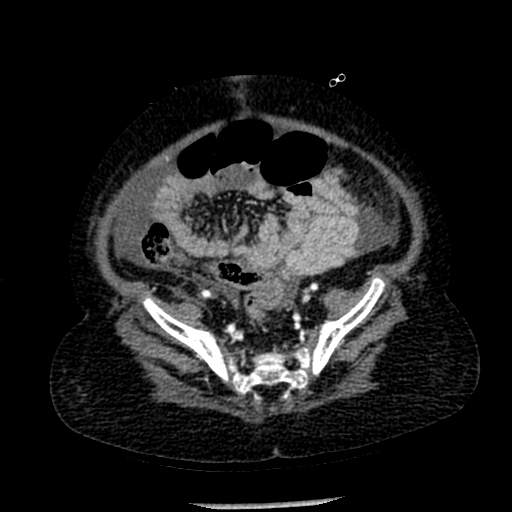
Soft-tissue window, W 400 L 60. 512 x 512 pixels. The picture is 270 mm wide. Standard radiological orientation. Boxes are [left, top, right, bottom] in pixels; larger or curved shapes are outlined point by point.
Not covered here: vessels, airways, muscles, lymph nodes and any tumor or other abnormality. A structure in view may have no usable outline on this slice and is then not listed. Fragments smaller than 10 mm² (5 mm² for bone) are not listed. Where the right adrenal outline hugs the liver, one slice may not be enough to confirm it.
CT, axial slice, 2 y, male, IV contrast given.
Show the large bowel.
Outline 155,220 166,224 172,242 184,253 187,258 197,260 194,265 185,268 170,263 168,265 168,269 166,270 163,267 152,266 143,259 139,250 140,237 147,227; [177, 133, 215, 178]; [201, 256, 273, 290]; area 12.4 cm².
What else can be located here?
Small bowel: outline 240,118 268,121 273,126 274,138 288,130 301,129 320,135 329,142 327,164 343,167 345,187 362,203 359,237 354,244 356,250 364,250 362,256 328,271 304,276 294,274 284,259 269,269 246,254 237,257 192,256 173,241 167,222 150,215 150,206 162,180 174,173 187,180 203,177 214,157 218,131 with a hole 233,190 242,191 259,201 278,196 289,205 289,209 283,217 266,212 257,230 248,224 244,215 238,234 227,239 201,236 183,220 183,212 200,193 210,198; area 54.5 cm²
Rectum: [243, 275, 285, 319]; area 3.4 cm²
Bone: outline 148,298 165,313 179,322 194,329 209,333 221,354 227,374 226,380 216,373 195,350 167,332 155,320 144,304 145,300; outline 263,354 278,354 281,356 281,366 289,371 303,371 307,377 305,386 301,388 294,387 290,382 282,380 278,383 270,385 264,383 254,383 251,384 245,392 240,391 237,388 240,387 240,384 234,381 234,376 236,373 249,376 255,372 259,365 256,359; [254, 393, 261, 403]; [283, 391, 288, 398]; [296, 348, 310, 367]; outline 375,278 381,280 383,286 371,309 341,338 323,367 317,373 314,373 312,369 314,350 318,344 322,327 327,322 338,320 352,309 367,293
Body surface (skin): outline 240,74 292,76 335,89 381,124 426,178 449,235 449,291 473,333 479,353 476,383 464,403 448,417 400,437 344,452 259,463 201,464 142,455 99,443 72,430 57,414 50,395 50,367 58,344 78,317 68,251 76,213 90,178 117,136 152,103 186,84